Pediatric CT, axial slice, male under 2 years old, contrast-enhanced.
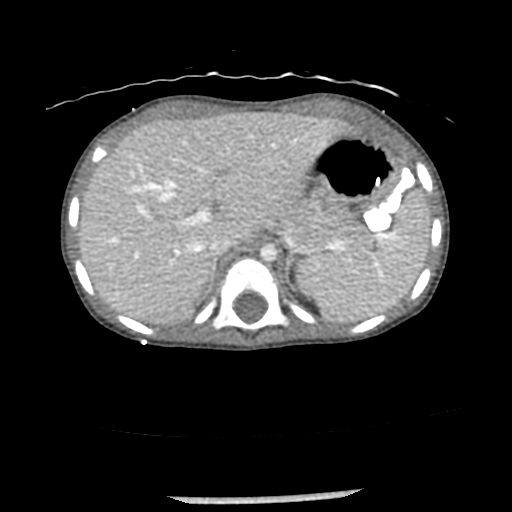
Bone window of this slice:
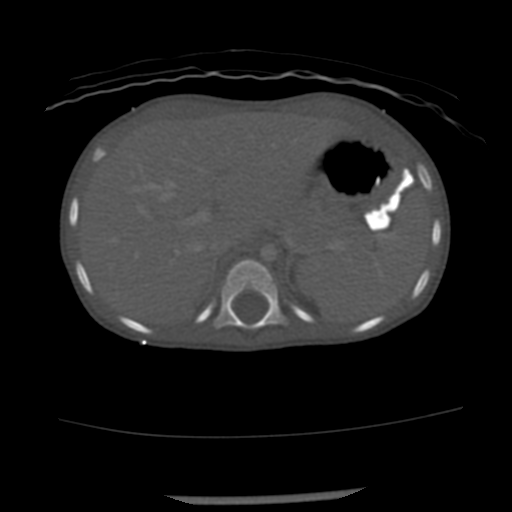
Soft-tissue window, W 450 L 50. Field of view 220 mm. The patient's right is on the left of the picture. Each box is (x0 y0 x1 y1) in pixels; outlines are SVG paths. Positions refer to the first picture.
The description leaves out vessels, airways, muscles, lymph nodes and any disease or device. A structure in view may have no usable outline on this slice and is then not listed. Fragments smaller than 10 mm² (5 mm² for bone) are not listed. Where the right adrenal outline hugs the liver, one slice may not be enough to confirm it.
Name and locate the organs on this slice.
Spinal canal: outline M247 290L258 292L265 298L266 301L265 311L258 319L254 321H244L236 314L233 309L234 299L238 294Z. Liver at outline M234 112L296 113L350 122L363 130L356 134L335 135L319 145L305 161L267 227L253 239L211 259L203 287L193 303V316L188 322L181 325L154 324L113 309L94 288L79 247L82 201L98 165L133 130L147 122Z. The spleen is at outline M418 186L423 189L429 208L430 236L423 266L414 282L394 304L380 313L347 323L325 320L315 303L299 289L295 278L296 262L304 256L321 252L343 258L368 259L376 249L377 235L393 229L405 196Z. The stomach is at outline M362 135L384 144L395 158L396 173L381 191L365 203L352 206L309 196L301 189L298 178L319 147L335 137Z. Pancreas at outline M286 204L311 214L325 224L351 225L367 229L374 237L372 251L362 257L347 256L327 247L301 249L286 244L272 227L273 221Z. Small intestine: outline M302 198H313L354 208L360 223L352 224L326 222L300 206L299 201Z. Large intestine at outline M403 162L411 168L417 182L404 193L390 227L386 230H379L374 233L362 222L358 214V209L370 202L389 186L398 174L399 165Z. Right adrenal gland: outline M214 260L216 262V267L210 291L206 298L200 304L195 305L207 285Z. Left adrenal gland at (285 250 297 291). Bones: (68 197 78 226); (76 260 93 293); (92 147 106 161); (118 316 152 334); (195 300 215 323); outline M245 259L254 260L264 266L273 279L277 288L279 310L285 318V324H267L253 329L235 325H223L217 328L214 325V320L220 313L221 289L228 271L236 263Z with a hole M245 288L258 291L268 302V309L262 318L250 325L244 323L231 307L233 299Z; (291 304 314 322); (352 315 384 332); (411 269 429 298); (417 163 432 191); (431 219 441 246). The skin surface is at outline M322 90L355 96L384 111L419 143L437 171L447 202L449 243L443 271L425 305L402 323L364 339L251 351L150 345L105 327L82 302L66 267L60 243V216L66 187L78 159L92 139L133 108L168 94H205L260 101Z.